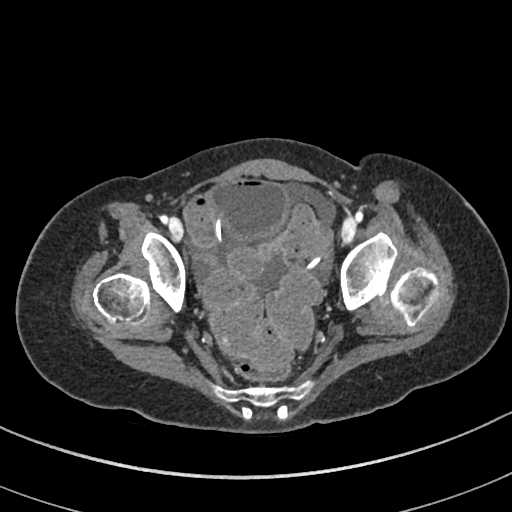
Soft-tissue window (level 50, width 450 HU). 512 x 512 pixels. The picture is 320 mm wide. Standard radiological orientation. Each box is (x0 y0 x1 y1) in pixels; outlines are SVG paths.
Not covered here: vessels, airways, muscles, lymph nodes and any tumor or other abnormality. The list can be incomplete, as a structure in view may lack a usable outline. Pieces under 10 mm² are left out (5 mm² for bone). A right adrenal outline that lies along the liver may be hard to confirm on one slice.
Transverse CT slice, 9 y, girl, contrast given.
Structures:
Head of the right femur: outline M118 273L135 276L147 282L150 296V312L147 319L140 324L118 325L109 323L93 302L92 290L95 285L103 278Z
Large bowel: (183 189 220 265); outline M305 203L310 205L317 221L334 232L331 274L321 302L311 307L315 322L312 342L307 349L273 368L258 367L247 360L231 357L224 353L216 339L199 286L211 271L228 265L226 256L231 250L260 244L281 235L287 229L292 207Z with a hole M277 256L284 258L287 271L276 290L261 292L250 282L266 262Z
Bladder: outline M237 179L265 180L278 184L284 189L288 200V212L282 227L276 234L248 242L236 239L226 232L213 204L212 192L216 186Z
Rectum: (238 362 290 381)
Head of the left femur: (390 267 438 327)
Remaining bones: outline M149 232L159 234L167 240L176 250L182 261L187 282L184 288L181 307L178 311H175L152 285L149 273V262L141 250L144 238Z; outline M305 382H309L310 387L309 389L301 393L297 398L292 397L290 399H277L269 405H257L249 399L226 400L216 396L212 390L213 385L228 391L245 390L249 388H296L301 387L302 384Z; (242 408 251 418); (278 406 287 418); outline M380 232L391 240L396 250L385 291L381 295L376 294L365 303L350 310L346 307L341 288L340 272L342 264L348 254L362 241H366Z
Body surface (skin): outline M254 138L305 142L349 161L376 153L393 154L415 161L446 180L483 220L510 272V314L491 348L459 375L419 389L390 407L271 437L224 435L161 425L128 411L86 405L48 382L24 351L17 330L15 308L22 270L50 219L70 200L107 180L150 174L202 150Z